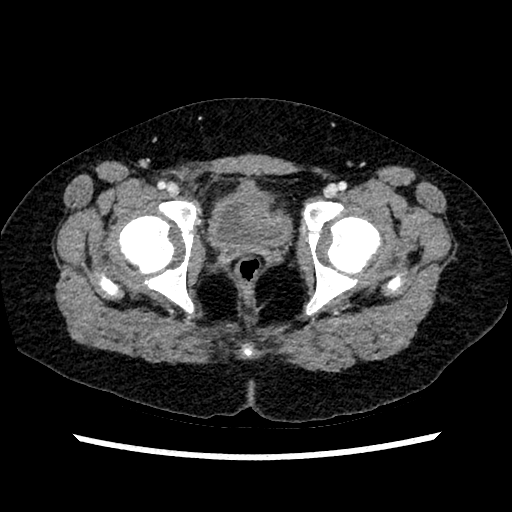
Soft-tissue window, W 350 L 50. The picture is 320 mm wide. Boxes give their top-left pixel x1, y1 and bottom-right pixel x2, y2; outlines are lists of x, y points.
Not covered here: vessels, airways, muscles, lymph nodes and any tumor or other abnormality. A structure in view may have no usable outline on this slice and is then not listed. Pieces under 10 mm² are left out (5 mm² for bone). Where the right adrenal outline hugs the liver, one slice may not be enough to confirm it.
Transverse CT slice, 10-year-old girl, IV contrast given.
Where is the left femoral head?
At x1=328 y1=216 x2=379 y2=272; x1=386 y1=271 x2=405 y2=293.
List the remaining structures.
- Right femoral head: outline [98, 270, 101, 271, 107, 278, 114, 281, 123, 290, 124, 295, 122, 298, 119, 299, 108, 295, 101, 289, 96, 278, 96, 272]; x1=118 y1=216 x2=173 y2=274
- Urinary bladder: outline [245, 179, 257, 183, 266, 190, 278, 206, 291, 217, 293, 220, 291, 232, 284, 241, 273, 247, 253, 244, 237, 249, 215, 248, 206, 238, 214, 206, 219, 198]
- Rectum: outline [246, 255, 255, 256, 261, 262, 259, 271, 252, 283, 251, 302, 248, 307, 245, 305, 242, 298, 238, 280, 233, 268, 234, 265, 243, 256]
- Uterus and cervix: x1=234 y1=245 x2=267 y2=256
- Other bones: outline [176, 200, 191, 203, 196, 209, 196, 217, 189, 231, 193, 235, 193, 239, 185, 276, 185, 289, 192, 304, 191, 312, 157, 290, 150, 288, 145, 283, 146, 280, 166, 270, 173, 270, 179, 267, 184, 260, 185, 243, 182, 237, 182, 230, 174, 220, 168, 217, 159, 208, 160, 204, 164, 202]; outline [318, 201, 334, 202, 340, 204, 343, 208, 338, 214, 325, 221, 321, 226, 315, 248, 316, 258, 323, 266, 356, 280, 356, 282, 352, 287, 344, 290, 309, 314, 306, 311, 316, 290, 316, 271, 308, 241, 308, 235, 311, 231, 305, 222, 304, 211, 308, 204]
- Skin surface: outline [219, 98, 288, 100, 333, 112, 410, 148, 464, 181, 510, 238, 510, 297, 496, 323, 421, 391, 364, 413, 302, 423, 279, 423, 250, 411, 209, 418, 177, 415, 80, 385, 26, 355, 15, 340, 1, 297, 1, 226, 30, 189, 69, 158, 164, 112]